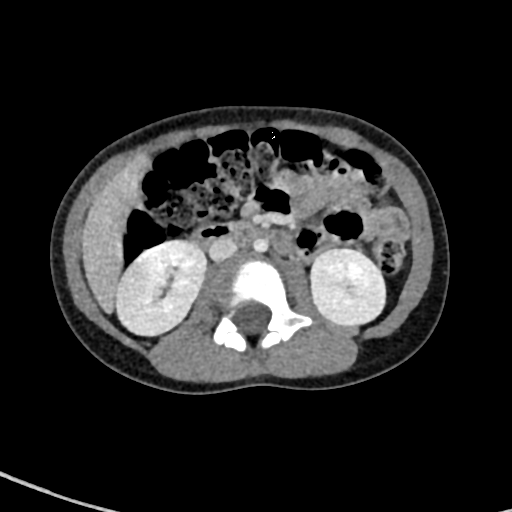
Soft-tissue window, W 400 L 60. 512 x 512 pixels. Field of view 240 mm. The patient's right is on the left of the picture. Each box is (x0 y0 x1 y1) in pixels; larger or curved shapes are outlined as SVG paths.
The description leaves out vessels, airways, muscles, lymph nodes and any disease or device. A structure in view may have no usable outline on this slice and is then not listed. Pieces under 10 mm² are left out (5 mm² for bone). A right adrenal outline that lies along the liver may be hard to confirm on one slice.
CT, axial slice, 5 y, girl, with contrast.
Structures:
| Organ or tissue | Where |
|---|---|
| Liver | outline M142 155H147V161L137 178L134 197L123 223L120 267L113 289V306L111 311H106L95 296L86 275L82 249L84 227L90 208L99 193L123 168Z |
| Right kidney | outline M174 240L192 242L202 250L205 271L201 283L189 308L173 327L158 335L135 334L120 322L116 312V292L120 280L128 266L143 252Z |
| Large intestine | outline M259 126L315 132L321 136V149L305 161L280 165L270 180L252 189L236 214L204 223L188 237L160 241L141 251L124 267V229L137 196L140 176L151 159L161 150L195 136H208L230 128L251 130Z; outline M349 148H358L371 154L385 170L390 181V185L382 190L372 188L365 181L360 171L350 166L343 159V151Z; (372 237 406 277) |
| Duodenum | outline M211 224H230L235 227L280 229L288 234L290 248L286 255H281L274 250L269 240L264 236L253 240H243L226 236L215 239L205 251L190 237L203 226Z |
| Pancreas | (234 221 251 225) |
| Small intestine | outline M326 146L356 170L370 189L388 191L401 204L411 228L409 239L393 234L379 235L371 242L368 254L348 245L330 246L319 251L305 265L292 253L290 230L296 225L291 214L269 211L255 213L250 218L240 216L257 186L270 183L283 166L310 162Z |
| Left kidney | outline M333 248H348L361 252L381 273L385 305L373 319L353 325H341L329 320L316 307L310 285L311 267L318 255Z |
| Bones | outline M225 317L236 327V331L243 338L245 342V348L243 350L240 351L232 347H227L223 343L219 344L214 340V334L222 319Z; outline M248 262L270 265L277 272L281 281L288 308L296 314L308 317L311 323L298 328L286 340L281 339L277 343L264 347L262 341L270 332L268 325L272 317L271 309L266 304L253 298L240 299L233 303L237 295L233 290L234 284L240 270Z |
| Skin surface | outline M222 105L301 106L349 114L390 134L421 166L443 214L449 247V278L443 309L433 331L405 361L370 379L331 389L249 387L188 394L151 387L116 372L97 359L76 337L56 298L49 257L54 218L69 186L95 154L118 138L162 118Z |